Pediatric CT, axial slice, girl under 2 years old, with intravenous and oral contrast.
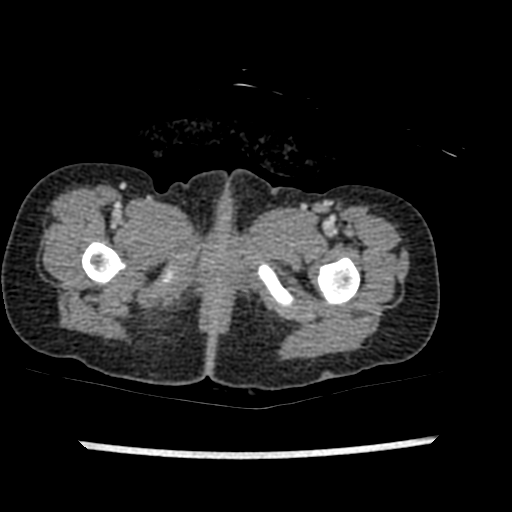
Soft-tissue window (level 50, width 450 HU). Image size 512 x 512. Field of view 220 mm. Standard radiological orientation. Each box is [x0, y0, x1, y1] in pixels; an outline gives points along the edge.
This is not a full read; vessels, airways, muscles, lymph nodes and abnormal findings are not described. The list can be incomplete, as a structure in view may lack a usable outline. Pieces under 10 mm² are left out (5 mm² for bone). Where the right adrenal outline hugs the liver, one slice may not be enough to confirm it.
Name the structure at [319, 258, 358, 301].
Left proximal femur.
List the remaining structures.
Other bones: [82, 242, 124, 282]; outline 262,264 266,264 273,271 281,286 292,297 291,301 288,304 285,305 280,303 270,293 267,286 258,273 259,267
Outer skin contour: outline 82,162 121,164 140,170 152,179 158,193 164,193 171,184 197,174 228,168 245,169 273,187 308,188 322,193 334,186 357,184 390,192 419,213 433,240 439,274 439,309 435,326 427,342 408,359 281,391 258,386 236,387 208,376 194,385 148,385 110,377 75,361 37,351 15,331 1,306 4,302 1,246 34,186 51,172